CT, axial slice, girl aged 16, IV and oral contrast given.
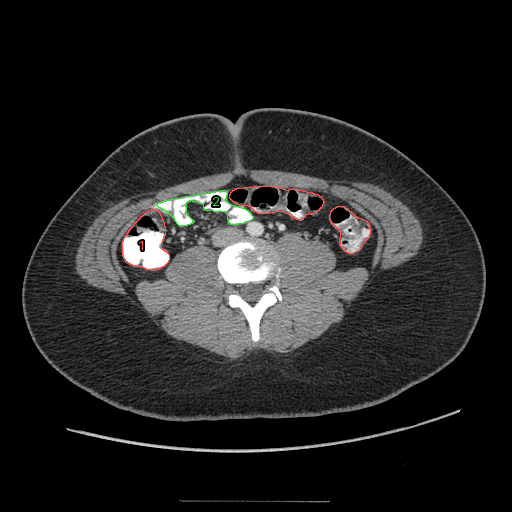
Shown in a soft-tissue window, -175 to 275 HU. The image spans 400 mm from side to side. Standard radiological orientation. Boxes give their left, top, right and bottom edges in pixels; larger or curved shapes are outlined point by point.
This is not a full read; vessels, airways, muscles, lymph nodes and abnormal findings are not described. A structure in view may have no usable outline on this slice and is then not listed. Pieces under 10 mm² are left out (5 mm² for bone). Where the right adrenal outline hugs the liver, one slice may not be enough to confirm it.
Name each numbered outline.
1: large intestine
2: small intestine
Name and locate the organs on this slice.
Large intestine: outline (151, 209) (157, 210) (163, 219) (165, 234) (161, 247) (169, 254) (168, 262) (164, 266) (153, 270) (132, 265) (125, 261) (122, 255) (122, 241) (124, 236) (140, 216); outline (254, 186) (277, 186) (286, 190) (297, 189) (312, 192) (321, 196) (324, 202) (315, 213) (306, 214) (303, 219) (299, 220) (282, 211) (258, 213) (249, 206) (239, 205) (229, 198) (230, 192) (236, 188); outline (337, 206) (344, 206) (357, 217) (367, 221) (370, 226) (369, 237) (363, 243) (361, 248) (353, 253) (346, 252) (340, 246) (340, 232) (329, 219) (330, 211); 33.9 cm²
Small intestine: outline (220, 190) (225, 190) (227, 192) (226, 200) (230, 204) (248, 210) (253, 218) (243, 223) (230, 224) (227, 219) (227, 214) (224, 211) (217, 212) (206, 210) (203, 208) (201, 203) (191, 200) (186, 203) (186, 212) (193, 222) (180, 226) (165, 210) (156, 205) (157, 203) (166, 200); 10.0 cm²
Bones: outline (241, 242) (250, 244) (254, 248) (252, 250) (249, 248) (243, 249) (238, 256) (241, 258) (238, 264) (241, 267) (252, 271) (256, 269) (260, 270) (266, 268) (267, 273) (263, 279) (257, 281) (249, 281) (246, 283) (229, 283) (222, 277) (217, 264) (219, 255) (228, 246); outline (274, 286) (277, 287) (282, 297) (280, 300) (277, 298) (273, 304) (268, 306) (264, 310) (259, 321) (259, 339) (257, 341) (254, 341) (251, 336) (250, 325) (248, 320) (239, 307) (232, 307) (229, 304) (229, 297) (232, 294) (238, 295) (252, 308) (256, 305) (264, 294) (272, 293) (273, 292) (270, 289)
Skin surface: outline (261, 108) (313, 112) (356, 126) (404, 154) (452, 198) (477, 236) (485, 266) (485, 294) (471, 336) (461, 352) (437, 373) (391, 399) (355, 411) (279, 419) (167, 421) (124, 411) (97, 399) (58, 372) (39, 351) (28, 330) (22, 306) (22, 288) (28, 263) (39, 239) (78, 187) (112, 152) (137, 134) (183, 116) (216, 114) (236, 118)